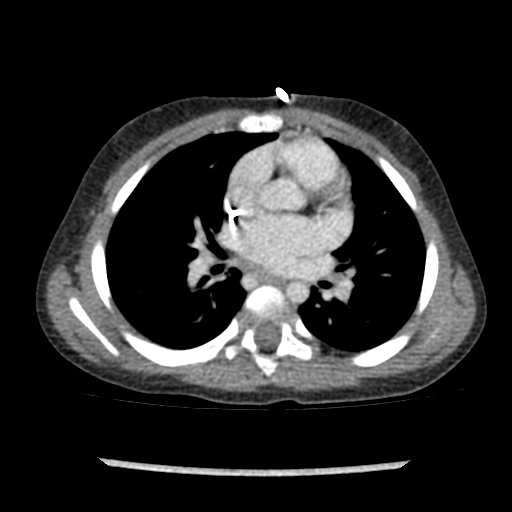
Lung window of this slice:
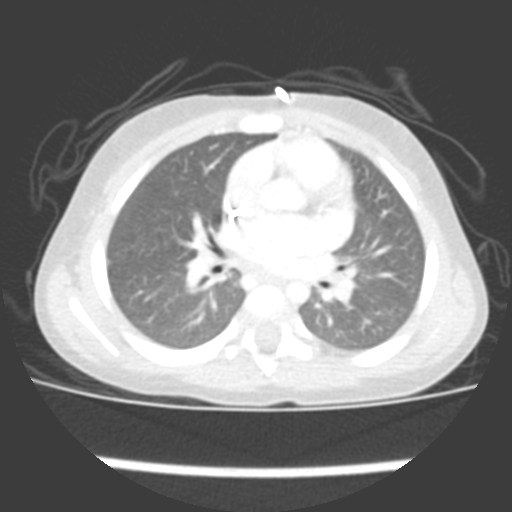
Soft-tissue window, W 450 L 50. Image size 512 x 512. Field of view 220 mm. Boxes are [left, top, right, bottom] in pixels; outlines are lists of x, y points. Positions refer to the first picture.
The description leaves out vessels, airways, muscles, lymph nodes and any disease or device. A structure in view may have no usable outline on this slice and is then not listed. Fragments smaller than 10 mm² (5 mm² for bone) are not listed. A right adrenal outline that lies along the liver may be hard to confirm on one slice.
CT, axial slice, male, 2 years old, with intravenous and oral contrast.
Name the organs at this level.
Spinal canal, right lung, left lung, heart and esophagus.
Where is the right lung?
Outline 230,132 270,134 273,137 248,149 233,163 221,198 219,226 206,228 197,212 191,219 191,240 183,243 197,253 185,264 185,291 188,294 200,293 202,297 196,309 197,316 190,323 202,321 207,303 214,311 217,309 214,290 227,280 232,280 245,294 228,323 210,339 191,347 165,345 137,328 122,312 112,294 106,256 110,233 126,201 162,159 205,136.
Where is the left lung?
Outline 338,147 363,155 391,183 410,210 423,241 423,274 411,312 385,340 363,349 346,349 322,339 306,326 299,311 313,296 316,297 313,306 318,310 334,302 349,310 352,293 357,287 355,280 360,270 360,259 339,253 354,230 358,205 354,198 352,170 340,156.
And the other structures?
Spinal canal: outline 266,320 273,322 279,329 279,342 272,349 265,349 259,347 255,339 255,333 258,326
Heart: outline 295,136 312,136 336,153 351,193 351,224 335,262 323,275 311,280 287,276 219,242 228,181 236,165 266,144
Esophagus: [256, 269, 284, 284]
Bones: outline 72,298 75,298 77,300 92,323 107,341 112,345 116,350 117,354 112,353 101,340 75,315 70,307 69,302; outline 99,242 103,250 105,261 105,272 109,293 109,307 101,299 95,286 92,275 91,256 95,246; outline 146,164 147,167 135,186 117,210 114,212 112,211 112,204 120,189 139,169; outline 234,319 238,325 237,333 225,342 215,356 206,361 184,365 166,366 156,363 135,349 125,335 127,333 130,334 140,340 169,350 190,350 202,346 216,338 231,324; [226, 346, 236, 357]; outline 266,115 278,117 281,120 280,125 275,129 263,129 259,131 249,131 242,128 240,125 241,122 249,116 261,117; [242, 330, 256, 351]; outline 262,286 271,286 277,289 282,295 283,299 280,305 273,304 270,308 260,314 248,308 246,306 246,301 254,290; [255, 354, 276, 374]; outline 284,323 286,323 290,327 292,335 297,340 310,348 311,356 308,359 302,359 288,353 284,355 277,354 277,349 282,338 282,324; [295, 319, 310, 337]; outline 400,336 408,337 405,344 396,353 386,360 372,366 361,366 354,362 354,359 361,354; outline 381,158 386,161 403,178 413,195 416,206 415,208 413,208 408,203 390,179 380,163; outline 431,243 434,245 436,249 438,259 437,276 432,294 425,307 420,311 419,306 425,272 426,257 428,248
Skin surface: outline 282,92 346,98 370,106 403,126 426,152 447,192 485,293 483,327 465,356 441,378 418,391 386,399 325,405 232,405 139,393 102,381 67,360 52,345 40,324 36,308 38,275 79,183 103,145 133,118 175,100